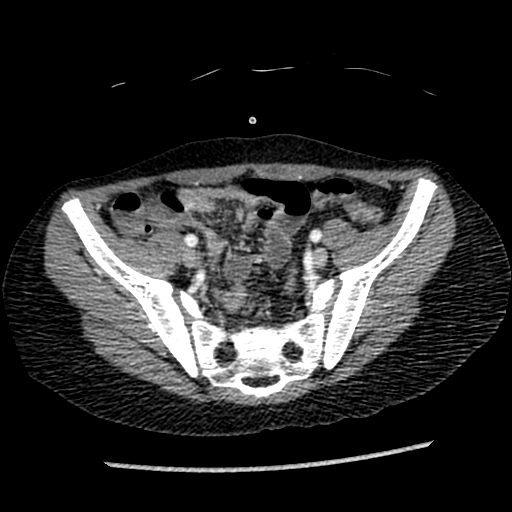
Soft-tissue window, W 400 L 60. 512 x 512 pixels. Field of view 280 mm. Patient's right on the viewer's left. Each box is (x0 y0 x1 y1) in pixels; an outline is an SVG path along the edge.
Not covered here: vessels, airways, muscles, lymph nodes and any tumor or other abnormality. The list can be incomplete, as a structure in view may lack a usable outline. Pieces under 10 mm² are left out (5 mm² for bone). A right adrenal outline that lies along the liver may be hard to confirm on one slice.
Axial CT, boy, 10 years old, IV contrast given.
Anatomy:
| Structure | Location |
|---|---|
| Small bowel | outline M244 177L302 181L316 185L322 192L295 234L285 264L273 268L260 263L253 268L250 275L251 303L244 312L235 314L226 312L216 299L202 233L189 225L166 226L155 221L149 205V193L163 184L207 187Z |
| Large bowel | (107 189 155 237); outline M335 188H345L366 201L379 206L385 213L383 219L374 224H359L355 222L347 215L341 207L340 201L333 190Z |
| Bone | outline M421 178L436 186L423 220L411 241L371 283L357 325L338 361L331 368L325 367L322 350L317 364L305 378L292 380L279 391L263 396L245 394L235 387L214 385L203 374L197 357L194 358L197 375L189 374L152 329L137 299L91 256L62 209L65 203L77 199L102 240L123 263L143 275L160 278L172 287L171 296L184 319L195 354L191 328L196 318L186 310L180 296L183 291L192 298L201 315L198 319L222 334L212 350V357L217 367L228 368L238 363L239 352L234 335L255 329L287 330L312 314V294L321 284L332 280L333 292L320 311L325 340L331 312L342 286L340 275L369 262L391 242L406 217Z with a hole M288 337L303 350L302 359L293 365L285 362L280 353Z with a hole M260 369L269 375L277 374L281 379L265 388H252L240 381L243 376Z |
| Body surface (skin) | outline M268 134L305 136L381 158L428 160L445 169L486 212L510 253V298L489 340L433 389L371 417L228 437L169 435L116 424L86 413L39 383L28 371L16 344L1 298V273L17 239L45 199L68 182L112 172L178 145L204 139Z |